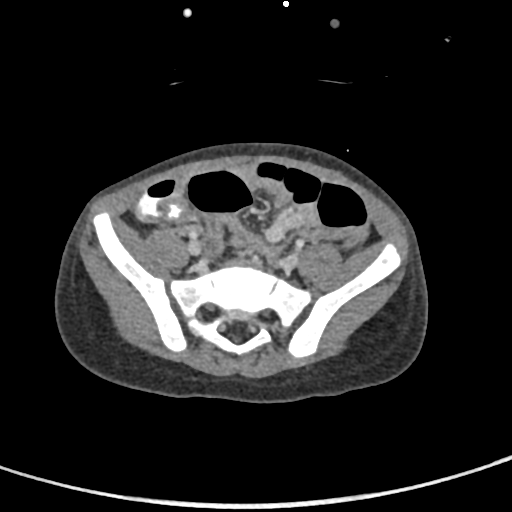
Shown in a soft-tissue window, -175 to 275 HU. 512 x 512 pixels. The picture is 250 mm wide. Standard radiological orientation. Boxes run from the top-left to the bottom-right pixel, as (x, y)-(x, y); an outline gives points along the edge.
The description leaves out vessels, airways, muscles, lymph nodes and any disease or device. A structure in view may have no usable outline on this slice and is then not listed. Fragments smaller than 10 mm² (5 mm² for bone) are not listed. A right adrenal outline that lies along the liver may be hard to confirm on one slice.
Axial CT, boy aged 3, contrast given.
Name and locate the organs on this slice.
Large intestine: (133, 176)-(182, 222); outline (214, 169) (235, 172) (246, 182) (253, 194) (253, 205) (246, 207) (238, 215) (242, 226) (250, 232) (262, 235) (273, 246) (281, 242) (286, 244) (276, 268) (248, 247) (233, 245) (226, 230) (222, 255) (211, 259) (204, 253) (206, 225) (189, 203) (185, 189) (192, 174); outline (325, 179) (351, 186) (358, 192) (367, 206) (369, 230) (366, 239) (358, 247) (345, 248) (338, 238) (311, 241) (294, 233) (298, 229) (314, 229) (318, 226) (316, 202) (321, 192) (322, 181)
Small intestine: outline (183, 174) (187, 174) (183, 187) (184, 197) (204, 224) (205, 233) (201, 236) (194, 229) (189, 229) (184, 234) (181, 234) (167, 224) (163, 217) (164, 205) (168, 201) (174, 199) (182, 189) (184, 182) (182, 177); outline (260, 159) (289, 164) (312, 172) (321, 179) (320, 190) (315, 200) (316, 226) (295, 229) (275, 243) (267, 239) (265, 234) (276, 212) (273, 196) (262, 188) (253, 190) (247, 181) (231, 168)
Bones: outline (103, 213) (109, 217) (117, 238) (127, 252) (149, 274) (163, 282) (169, 305) (185, 341) (185, 346) (181, 350) (175, 351) (165, 344) (155, 318) (143, 296) (112, 263) (103, 250) (94, 224) (94, 218); outline (231, 267) (252, 268) (271, 275) (306, 292) (309, 300) (287, 325) (270, 307) (248, 312) (226, 309) (207, 301) (200, 304) (193, 315) (187, 315) (172, 293) (172, 283) (176, 280) (193, 280); outline (192, 318) (201, 324) (205, 325) (217, 322) (217, 332) (221, 336) (236, 345) (244, 344) (256, 336) (262, 330) (267, 332) (269, 335) (269, 339) (252, 349) (242, 353) (229, 351) (220, 347) (197, 332) (189, 323); outline (387, 245) (393, 246) (397, 252) (398, 265) (386, 276) (343, 303) (334, 312) (325, 325) (312, 353) (301, 357) (293, 355) (289, 349) (292, 337) (309, 316) (316, 301) (358, 276) (378, 257)
Skin surface: outline (238, 142) (293, 144) (330, 154) (372, 180) (403, 211) (413, 229) (421, 256) (427, 287) (427, 324) (419, 352) (397, 376) (346, 393) (283, 403) (170, 397) (107, 381) (81, 365) (66, 348) (56, 321) (54, 294) (64, 248) (84, 207) (111, 184) (169, 158) (208, 146)